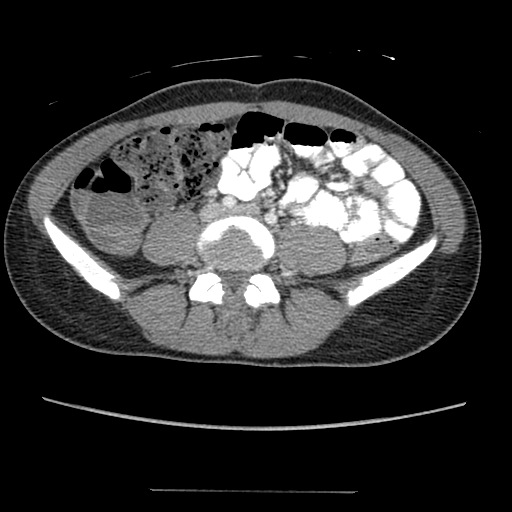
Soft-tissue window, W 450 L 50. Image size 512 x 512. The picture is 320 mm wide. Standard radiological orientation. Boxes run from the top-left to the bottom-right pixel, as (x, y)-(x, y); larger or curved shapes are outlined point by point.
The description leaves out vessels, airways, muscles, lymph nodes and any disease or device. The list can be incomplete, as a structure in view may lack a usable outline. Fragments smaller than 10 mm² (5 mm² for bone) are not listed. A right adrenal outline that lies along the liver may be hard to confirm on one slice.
Axial CT image, female, 16 years old, with intravenous and oral contrast.
Outlined structures:
Large intestine: outline (224, 121) (232, 121) (234, 125) (219, 160) (219, 178) (210, 189) (194, 199) (181, 198) (172, 205) (152, 211) (141, 242) (131, 255) (112, 255) (92, 244) (69, 200) (72, 181) (84, 166) (118, 143) (154, 128) (175, 123); (348, 233)-(401, 267)
Small intestine: outline (249, 111) (263, 111) (288, 120) (352, 130) (384, 149) (401, 165) (420, 197) (418, 221) (410, 237) (402, 243) (387, 232) (377, 232) (346, 243) (329, 229) (306, 224) (284, 209) (267, 206) (283, 195) (289, 180) (299, 171) (311, 171) (315, 167) (312, 161) (298, 157) (289, 147) (278, 151) (281, 162) (269, 172) (272, 183) (253, 199) (244, 201) (221, 193) (217, 184) (222, 175) (222, 159) (235, 129) (235, 118)
Bones: outline (45, 218) (48, 218) (100, 267) (113, 276) (111, 280) (117, 285) (119, 290) (119, 296) (117, 298) (112, 298) (93, 287) (76, 267) (61, 254) (46, 229) (44, 223); (189, 272)-(224, 303); outline (230, 216) (248, 216) (256, 219) (262, 224) (269, 241) (274, 246) (272, 255) (266, 259) (264, 258) (262, 251) (253, 243) (249, 234) (245, 230) (238, 227) (237, 228) (234, 225) (229, 226) (218, 239) (203, 243) (201, 249) (198, 245) (198, 242) (200, 240) (201, 234) (208, 225) (216, 220); (244, 274)-(279, 307); outline (432, 239) (435, 239) (436, 241) (432, 250) (421, 262) (406, 274) (358, 303) (354, 305) (350, 305) (348, 303) (348, 299) (346, 297) (348, 291) (351, 288) (359, 286) (362, 278) (372, 274)
Skin surface: outline (202, 78) (244, 82) (305, 78) (331, 84) (355, 95) (410, 131) (451, 166) (463, 181) (475, 206) (481, 236) (481, 259) (471, 299) (440, 338) (409, 357) (370, 367) (201, 363) (92, 351) (54, 334) (28, 311) (10, 281) (1, 256) (2, 226) (14, 194) (27, 172) (51, 148) (88, 124) (156, 90)